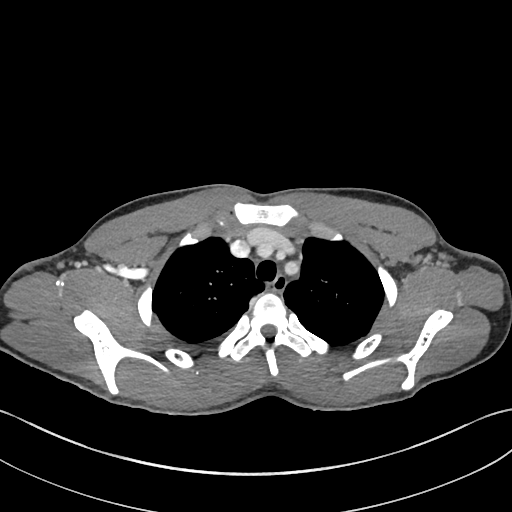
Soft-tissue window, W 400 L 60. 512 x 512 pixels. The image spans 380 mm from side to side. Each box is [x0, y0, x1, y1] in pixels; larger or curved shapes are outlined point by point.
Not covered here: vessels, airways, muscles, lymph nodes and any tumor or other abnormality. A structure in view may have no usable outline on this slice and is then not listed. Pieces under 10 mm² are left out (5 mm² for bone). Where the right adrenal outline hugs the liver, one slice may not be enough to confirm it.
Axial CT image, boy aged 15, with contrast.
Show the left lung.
Outline 308,238 346,242 371,265 381,283 383,300 371,326 364,335 347,343 329,343 308,330 284,299 286,287 300,278 304,259 302,249.
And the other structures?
- Right lung: outline 208,238 220,238 234,258 251,261 253,276 263,288 250,296 247,308 222,333 201,341 187,341 168,330 160,320 152,308 152,293 166,263 179,248 193,246
- Spinal canal: [261, 324, 276, 337]
- Esophagus: outline 280,273 282,273 285,276 285,284 281,290 273,291 270,289 270,285
- Bones: outline 85,310 90,311 101,320 112,337 122,347 149,356 167,370 165,371 155,364 141,358 124,356 115,366 114,381 118,391 117,393 112,393 108,389 97,363 92,341 83,334 74,323 74,318; outline 149,287 151,289 151,317 149,325 146,325 140,317 138,311 138,301 142,294; outline 169,349 177,349 186,353 191,359 192,364 186,368 176,365 166,355 166,352; [180, 234, 197, 244]; outline 266,294 273,294 279,298 285,309 285,317 288,319 290,314 294,314 307,331 326,343 326,350 319,353 313,349 308,355 303,356 285,344 276,345 277,327 272,323 265,323 260,327 260,333 264,338 262,345 255,345 238,360 229,354 221,357 219,351 223,341 244,315 250,321 252,319 255,303; outline 237,203 252,204 258,206 288,205 297,214 292,216 281,226 264,222 253,222 243,224 238,219 235,213 234,206; outline 270,349 273,351 278,370 275,375 273,375 270,372 266,356 267,351; [333, 234, 341, 239]; outline 439,309 450,312 452,317 445,326 434,334 426,350 416,362 414,381 410,388 404,389 402,387 402,383 408,376 407,366 402,361 393,363 380,363 366,368 347,379 344,378 345,373 370,362 384,360 390,357 398,357 409,353 415,346 426,320; outline 374,334 379,334 381,337 375,348 369,354 362,358 354,357 354,354 358,346 364,340; outline 380,267 387,272 394,281 396,287 397,294 395,301 392,305 390,305 384,286 378,273 378,269
- Skin surface: outline 212,184 238,186 261,193 296,188 365,188 411,202 428,216 450,244 485,256 501,268 511,288 510,334 486,360 427,385 406,399 340,411 310,409 279,397 261,397 218,413 158,413 112,403 0,350 0,287 18,268 71,246 103,216 132,200